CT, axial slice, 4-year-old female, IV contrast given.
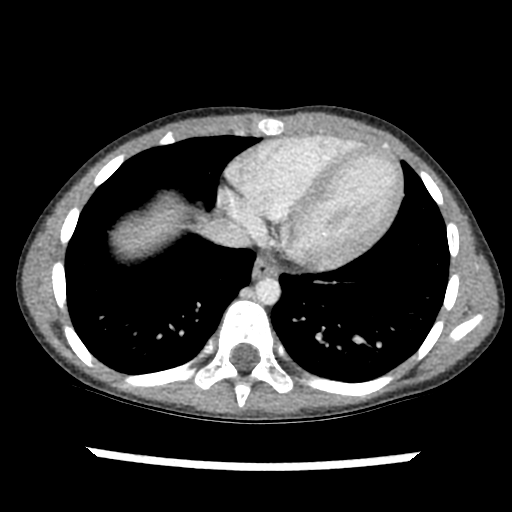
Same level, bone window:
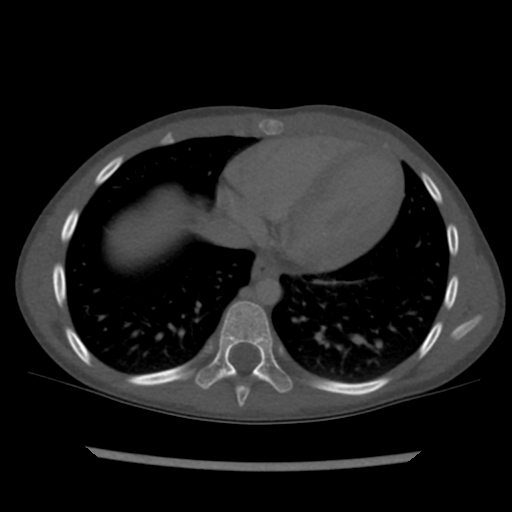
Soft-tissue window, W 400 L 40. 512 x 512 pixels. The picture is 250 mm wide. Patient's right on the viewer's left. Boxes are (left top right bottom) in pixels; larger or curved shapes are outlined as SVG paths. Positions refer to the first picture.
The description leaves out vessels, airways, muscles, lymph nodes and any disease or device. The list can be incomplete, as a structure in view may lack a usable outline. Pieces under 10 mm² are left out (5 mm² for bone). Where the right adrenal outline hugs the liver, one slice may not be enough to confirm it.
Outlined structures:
- Spinal canal: (229 343 260 370)
- Right lung: outline M211 136H239L255 140L227 161L217 179L213 200L191 197L177 185L157 187L140 202L122 211L105 229V253L112 265L133 270L153 262L186 238L194 236L216 246L250 250L255 256L249 281L226 305L215 329L190 359L156 371H119L101 361L74 327L66 294L68 244L88 201L127 160L158 146Z; 60.5 cm²
- Left lung: outline M404 163L423 183L445 225L449 265L441 305L416 350L380 375L362 381H347L309 371L292 358L272 324V309L282 296L280 277L283 274L300 276L330 272L371 249L391 227L400 209L405 195Z with a hole M323 325L324 338L329 344L327 347L314 338Z with a hole M355 333L366 342L355 344L351 340Z; 48.5 cm²
- Heart: outline M300 133L340 136L383 148L397 158L403 178L399 207L383 234L353 259L322 271L297 268L262 250L217 206L220 179L237 155L268 138Z; 46.4 cm²
- Esophagus: (252 257 279 280); 1.1 cm²
- Liver: outline M163 190H172L195 206L196 212L189 225L156 253L137 260L120 261L110 245L112 228L130 212L143 209Z; 9.1 cm²
- Bones: (51 263 65 307); (60 208 78 242); outline M66 327L72 329L89 353L91 357L90 366L84 363L72 349L65 334Z; (94 155 123 185); outline M186 364H188L187 369L193 370V373L183 380H175L172 382L155 386H135L126 381L129 377L132 376L160 372L176 368L179 366H183Z; (160 132 173 143); outline M243 300L256 303L265 313L272 338L271 349L274 359L292 382L291 388L286 392L281 393L268 382L252 376V371L261 358L259 350L248 342H240L230 350L228 359L236 370L234 376L223 377L206 389L195 382L196 374L214 359L218 351L220 331L229 308Z; (205 343 213 352); (235 384 249 406); (258 119 283 134); (278 344 283 354); outline M383 377H389L391 379L379 389L362 396L332 393L315 388L309 383L312 380L320 379L351 384L368 382Z; (418 321 442 359); (421 172 442 203); (444 275 459 309); (447 223 459 256); (450 314 481 340)
- Skin surface: outline M313 105L357 110L396 126L430 155L465 200L495 260L505 298L496 334L469 366L433 389L362 413L292 423H229L183 417L118 401L73 377L47 353L20 308L16 290L18 263L38 218L85 162L128 132L177 112L217 106L278 109Z